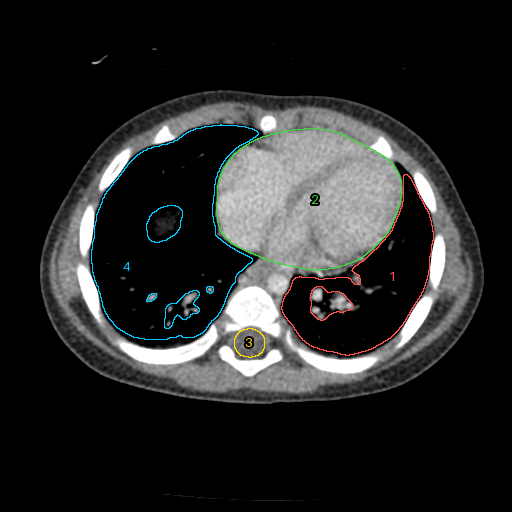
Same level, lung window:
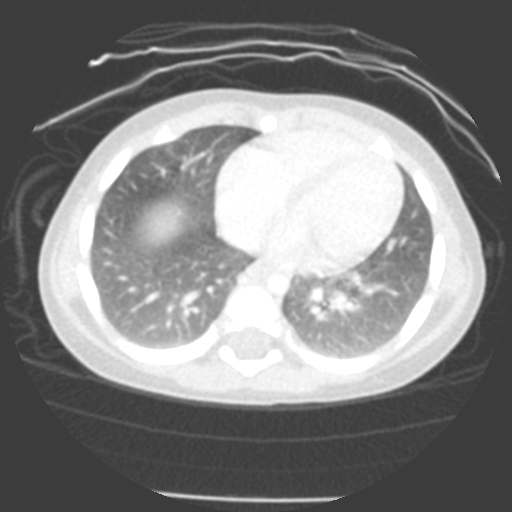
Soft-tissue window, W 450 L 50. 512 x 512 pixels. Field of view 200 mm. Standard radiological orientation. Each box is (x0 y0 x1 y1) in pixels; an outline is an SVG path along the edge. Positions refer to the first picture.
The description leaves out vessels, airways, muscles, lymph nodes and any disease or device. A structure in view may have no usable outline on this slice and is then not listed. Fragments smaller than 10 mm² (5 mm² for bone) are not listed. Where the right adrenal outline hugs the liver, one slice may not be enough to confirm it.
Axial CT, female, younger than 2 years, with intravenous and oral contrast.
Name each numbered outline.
1: left lung
2: heart
3: spinal canal
4: right lung
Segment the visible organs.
Right lung: outline M220 124L245 126L258 132L237 147L221 165L215 179L212 204L215 234L251 257L252 261L236 275L220 312L202 333L186 338L180 335L167 339L133 337L117 328L108 318L92 272L94 225L102 198L127 164L143 150L172 142L195 128Z with a hole M168 205L177 206L182 211L180 226L165 240L152 241L146 229L149 217Z with a hole M193 290L199 293L193 302L199 310L185 319L177 314L166 328V307Z
Heart: outline M304 128L338 132L375 150L393 164L401 180L400 202L388 232L365 255L338 267L314 270L270 261L231 243L217 222L218 180L232 155L262 136Z
Spinal canal: (234 328 264 357)
Esophagus: (249 266 271 278)
Left lung: outline M404 174L411 178L427 209L433 231L429 270L421 295L399 329L371 349L345 355L309 345L298 335L281 309L292 280L299 276L319 279L348 277L358 284L359 276L351 270L392 229L402 205Z with a hole M317 286L327 292L342 293L352 307L318 319L310 311V294Z
Bones: outline M79 265H82L87 269L95 286L98 296V313L100 321L92 313L83 296L77 275V268Z; (79 206 93 255); (100 149 129 189); outline M212 326L215 327L217 336L208 348L200 355L179 363L154 364L143 362L124 351L118 343L122 341L141 348L153 350L178 348L187 346L199 340L209 331Z; (154 126 173 142); outline M223 346H227L233 352L234 357L238 360H262L272 350H277L281 358L260 369L252 375H245L221 357L219 350Z; (226 286 279 335); (260 116 275 130); outline M296 348L302 349L324 358H332L338 360H350L364 357H375L377 359L370 366L361 371L344 374L330 372L317 368L307 362L295 349Z; (371 137 391 157); outline M425 296L430 297L432 300L426 316L409 339L400 346H397L402 338L401 332L408 318L419 301Z; (414 172 435 211); (430 235 445 288)
Skin surface: outline M213 90L320 95L355 101L400 121L433 150L447 170L473 224L482 258L483 284L469 324L454 345L432 366L405 383L368 395L324 401L229 403L159 393L116 381L93 370L62 341L44 304L40 260L50 224L70 186L99 145L126 121L162 102Z